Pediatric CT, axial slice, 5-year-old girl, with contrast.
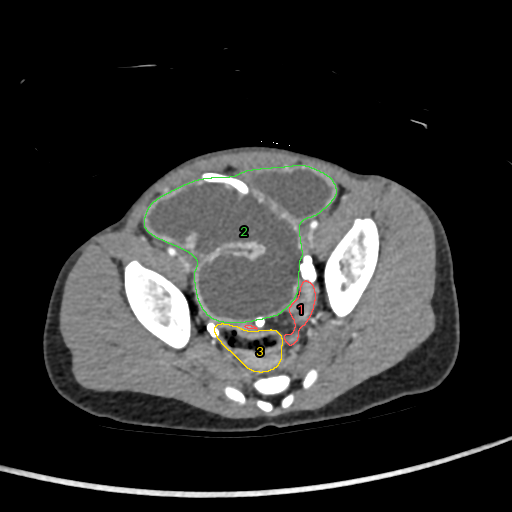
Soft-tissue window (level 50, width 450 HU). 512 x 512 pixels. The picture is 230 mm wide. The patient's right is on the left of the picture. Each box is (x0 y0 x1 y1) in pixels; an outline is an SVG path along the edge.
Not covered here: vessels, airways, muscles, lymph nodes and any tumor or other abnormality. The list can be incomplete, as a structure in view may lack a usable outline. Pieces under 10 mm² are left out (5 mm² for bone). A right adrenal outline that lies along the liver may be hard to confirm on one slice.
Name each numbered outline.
1: large intestine
2: small intestine
3: rectum
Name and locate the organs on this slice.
Small intestine: outline M292 165H305L323 172L332 179L336 188L331 202L299 225L302 256L294 299L277 315L262 319L223 322L211 318L197 298L194 282L196 259L146 230L144 217L148 207L160 196L194 180Z; 38.8 cm²
Rectum: (214 323 282 372); 4.6 cm²
Large intestine: outline M305 280L310 282L314 288L315 300L313 309L305 324L299 329L297 340L293 344L289 345L285 341L284 335L290 334L295 326L294 320L289 312V307L298 297L300 286L302 282Z; 2.0 cm²
Bones: outline M134 260L164 277L185 298L189 311L190 334L182 347L175 348L153 334L140 322L131 308L125 290V268Z; (225 387 244 403); (254 375 289 393); (257 401 272 411); (282 395 293 407); (304 370 316 387); outline M358 218L362 220L369 218L375 224L378 234L377 260L373 273L356 304L350 312L339 316L330 305L324 273L332 252Z
Skin surface: outline M248 146L299 152L350 170L382 176L408 188L429 206L447 238L458 304L459 342L447 375L424 392L354 415L245 432L188 431L127 424L91 414L70 402L52 383L43 351L50 297L66 261L174 167L209 152Z